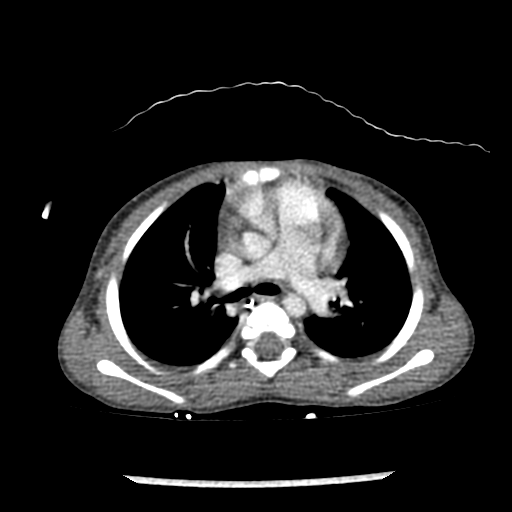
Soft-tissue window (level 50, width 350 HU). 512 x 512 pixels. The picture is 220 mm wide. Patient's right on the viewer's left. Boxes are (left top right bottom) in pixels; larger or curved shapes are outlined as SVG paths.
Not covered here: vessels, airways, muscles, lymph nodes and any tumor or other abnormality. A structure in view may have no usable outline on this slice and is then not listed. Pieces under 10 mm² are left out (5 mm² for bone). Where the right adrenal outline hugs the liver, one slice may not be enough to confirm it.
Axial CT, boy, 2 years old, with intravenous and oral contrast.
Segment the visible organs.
- Right lung: outline M207 183L221 184L224 188L217 212L213 278L202 290L197 285L191 290L189 304L194 308L212 296L222 298L239 288L253 289L258 285L262 288L223 303L225 313L237 322L214 353L198 363L172 365L148 356L130 338L120 311V284L128 259L145 232L185 194Z; 26.1 cm²
- Heart: outline M285 184H299L318 190L331 201L343 219L346 232L343 257L330 273L318 279L257 280L243 272L226 251L227 215L237 199L255 190Z; 18.2 cm²
- Esophagus: (241 296 263 309)
- Spinal canal: (254 333 281 357)
- Left lung: outline M332 189L352 198L385 227L401 252L411 285L409 309L395 336L380 349L355 357L336 355L321 347L310 338L304 325L311 316L326 319L339 316L331 302L338 300L341 307L354 306L346 287L348 278L338 274L350 240L344 217L328 195Z; 17.4 cm²
- Bones: outline M101 360H108L112 362L129 376L145 384L171 392L180 397L182 401H174L160 393L143 387L128 379L101 372L97 367L98 362Z; outline M112 279L115 281L117 287L119 315L126 338L136 354L151 369L140 363L124 348L112 329L106 306V293L108 285Z; outline M160 207L162 208L161 211L142 233L131 248L127 256L124 257L125 247L133 233L149 215Z; outline M227 346L231 347L228 353H226L213 366L197 372L199 366L214 357Z; outline M266 302H271L279 307L294 330L289 340V346L295 350V353L283 366L270 376L251 364L242 354V351L248 346L247 344L250 340L242 336V330L247 324L246 318L254 308Z with a hole M264 330H272L285 339L283 343L286 349L282 353L281 358L277 361L257 362L255 354L250 349L255 342L254 339Z; (243 168 278 184); (319 352 334 360); outline M424 349H428L433 353V357L427 363L403 371L389 379L368 387L359 393H349L351 389L357 386L395 372L404 366L418 352Z; outline M418 290L421 291L423 300L420 317L414 330L405 343L398 350L388 358L379 361V359L394 342V340L404 326L412 306L414 294Z; outline M381 214H384L391 219L404 234L412 253L413 261L411 267L409 266L398 242L382 220L380 215Z
- Skin surface: outline M288 158L317 160L368 176L400 194L415 209L425 225L443 277L471 323L473 345L465 364L440 387L381 407L324 409L264 402L209 415L186 410L157 413L114 407L81 391L62 368L58 342L98 239L110 219L137 194L177 172L224 160Z